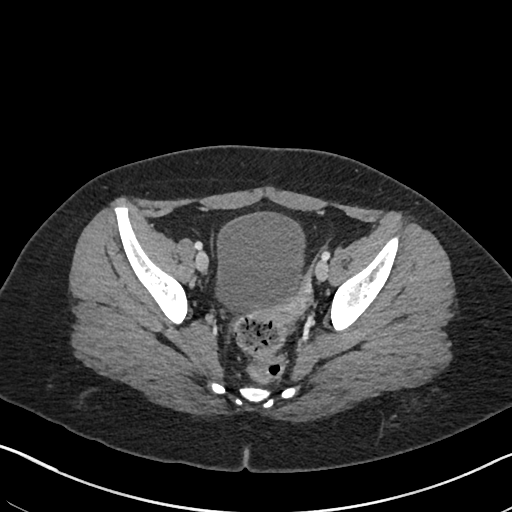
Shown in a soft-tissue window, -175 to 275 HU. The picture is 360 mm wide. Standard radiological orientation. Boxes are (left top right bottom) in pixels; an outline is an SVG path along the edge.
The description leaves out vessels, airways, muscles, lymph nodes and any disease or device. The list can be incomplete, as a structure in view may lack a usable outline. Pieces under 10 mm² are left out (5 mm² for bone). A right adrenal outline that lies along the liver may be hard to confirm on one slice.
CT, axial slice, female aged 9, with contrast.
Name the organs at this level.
Urinary bladder, rectum, uterus and cervix and gonad (ovary).
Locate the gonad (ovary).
At (305 292 313 305).
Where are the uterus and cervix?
Outline M300 290H303L304 293L305 308L299 317L284 323L273 318L262 319L254 315L256 311L271 310L277 306L289 304L296 298Z.
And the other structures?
- Urinary bladder: outline M267 211L292 218L303 232V263L298 289L289 302L251 312H236L222 304L214 292L218 278L217 237L233 220Z
- Rectum: outline M245 315L253 316L259 320L276 321L287 330L286 340L280 348L285 359V367L281 376L273 383L265 385L256 383L246 370L252 361V356L237 345L233 336L235 322Z
- Bones: outline M117 207L127 208L131 228L148 258L182 287L187 302V311L179 323L173 322L163 312L133 270L120 237L115 212Z; (212 383 224 393); (240 388 268 401); (264 400 272 407); (282 388 294 397); outline M393 238L397 239V249L389 274L380 290L352 323L342 330H337L332 323L331 306L338 288L365 268Z
- Skin surface: outline M221 145L303 148L357 160L418 192L462 227L511 275V408L443 441L405 455L333 471L264 475L249 471L222 473L176 462L147 461L79 437L2 401L0 286L33 234L78 189L105 172L163 154Z